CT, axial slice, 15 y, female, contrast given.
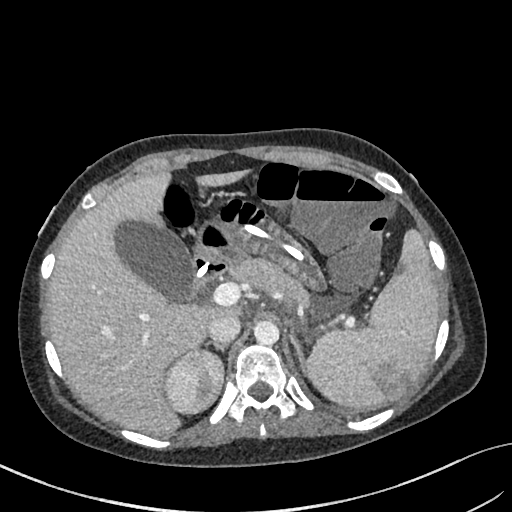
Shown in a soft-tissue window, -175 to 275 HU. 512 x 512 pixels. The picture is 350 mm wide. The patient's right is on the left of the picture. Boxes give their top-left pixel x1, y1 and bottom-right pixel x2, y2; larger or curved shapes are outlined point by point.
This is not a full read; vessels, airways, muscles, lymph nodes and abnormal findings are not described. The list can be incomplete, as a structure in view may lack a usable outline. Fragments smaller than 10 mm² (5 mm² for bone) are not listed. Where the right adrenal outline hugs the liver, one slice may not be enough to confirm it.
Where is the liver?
Outline [159, 172, 170, 174, 158, 204, 160, 220, 141, 217, 117, 220, 110, 233, 116, 259, 125, 270, 170, 305, 213, 306, 236, 312, 214, 318, 203, 342, 176, 357, 168, 366, 162, 384, 163, 396, 179, 416, 179, 423, 169, 437, 118, 427, 84, 407, 66, 379, 48, 323, 52, 273, 68, 233, 113, 190]; outline [244, 170, 247, 170, 247, 172, 239, 179, 220, 185, 202, 184, 198, 179, 206, 175].
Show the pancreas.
Outline [252, 258, 269, 260, 296, 279, 310, 295, 308, 298, 309, 306, 306, 308, 301, 305, 289, 305, 279, 293, 271, 295, 244, 281, 234, 279, 230, 275, 229, 268, 242, 262, 247, 262].
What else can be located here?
- Gallbladder: outline [127, 219, 158, 224, 169, 230, 182, 243, 194, 267, 195, 289, 191, 299, 171, 303, 121, 263, 114, 250, 112, 232, 119, 221]
- Large intestine: outline [172, 181, 186, 187, 195, 207, 196, 220, 192, 226, 186, 229, 176, 229, 171, 226, 166, 221, 161, 212, 161, 198, 166, 187]; outline [269, 161, 350, 174, 377, 186, 396, 200, 397, 207, 382, 233, 380, 268, 371, 287, 360, 287, 353, 293, 336, 289, 328, 274, 327, 257, 291, 227, 292, 206, 275, 207, 258, 199, 256, 176, 260, 167]
- Right kidney: outline [194, 350, 209, 351, 219, 357, 224, 369, 223, 382, 216, 398, 206, 409, 191, 414, 180, 413, 171, 407, 166, 398, 164, 391, 166, 375, 170, 366, 177, 359]
- Stomach: outline [206, 220, 216, 223, 227, 231, 241, 245, 249, 258, 235, 265, 231, 265, 224, 260, 211, 260, 195, 253, 193, 248, 198, 227]
- Duodenum: outline [194, 255, 200, 256, 211, 262, 224, 261, 227, 264, 227, 268, 221, 274, 198, 289, 196, 269, 193, 259]
- Right adrenal gland: x1=204 y1=341 x2=223 y2=352
- Small intestine: outline [233, 197, 248, 200, 264, 209, 314, 257, 327, 285, 325, 291, 312, 291, 276, 262, 251, 255, 232, 233, 212, 219, 214, 212]
- Spinal canal: outline [257, 381, 263, 381, 271, 385, 273, 390, 268, 397, 264, 399, 258, 399, 247, 393, 248, 388]
- Left adrenal gland: outline [289, 335, 292, 335, 296, 339, 301, 348, 304, 357, 303, 366, 305, 377, 298, 359, 296, 349, 289, 340]
- Spleen: outline [409, 229, 416, 230, 421, 236, 437, 285, 437, 327, 428, 363, 415, 383, 391, 401, 370, 407, 342, 405, 324, 396, 312, 384, 306, 370, 306, 359, 320, 336, 337, 329, 361, 330, 367, 326, 376, 299, 396, 269, 404, 234]
- Bones: outline [50, 254, 54, 256, 54, 263, 51, 273, 45, 278, 41, 272, 41, 265, 44, 259]; outline [48, 341, 52, 344, 57, 355, 61, 375, 55, 372, 48, 361, 45, 349, 46, 342]; x1=82 y1=194 x2=95 y2=208; outline [124, 430, 139, 433, 161, 442, 168, 442, 168, 444, 163, 447, 153, 447, 141, 444, 128, 439, 122, 433]; outline [255, 345, 271, 348, 279, 358, 285, 375, 283, 392, 294, 406, 293, 413, 282, 417, 281, 410, 275, 404, 258, 409, 249, 405, 244, 409, 241, 421, 232, 416, 228, 409, 217, 422, 211, 423, 210, 418, 223, 397, 227, 383, 231, 382, 235, 387, 237, 386, 235, 375, 238, 356, 244, 349] with a hole [258, 377, 265, 380, 273, 388, 273, 393, 262, 403, 247, 394, 247, 389]; x1=260 y1=424 x2=265 y2=435; outline [291, 377, 293, 377, 296, 380, 300, 389, 312, 404, 313, 407, 311, 409, 306, 409, 300, 405, 292, 397, 286, 388, 288, 381]; outline [387, 410, 392, 410, 391, 415, 386, 420, 370, 429, 358, 430, 351, 428, 348, 425, 350, 422, 360, 422]; outline [379, 172, 391, 176, 398, 183, 401, 188, 401, 192, 393, 192, 381, 185, 375, 179, 376, 174]; outline [431, 241, 436, 243, 443, 252, 444, 265, 442, 269, 440, 269, 435, 264, 431, 256, 429, 249, 429, 243]; outline [444, 320, 447, 322, 448, 326, 447, 337, 441, 353, 436, 358, 436, 339, 440, 326]
- Skin surface: outline [288, 128, 334, 130, 373, 144, 409, 172, 439, 209, 467, 258, 483, 310, 487, 350, 477, 383, 462, 397, 410, 427, 343, 453, 298, 463, 255, 467, 154, 465, 93, 449, 64, 434, 46, 417, 32, 396, 22, 368, 18, 343, 18, 306, 24, 273, 40, 229, 53, 207, 89, 166, 131, 142, 167, 134, 235, 134]